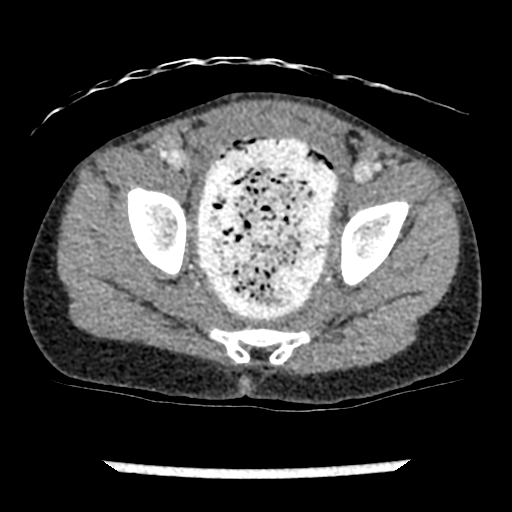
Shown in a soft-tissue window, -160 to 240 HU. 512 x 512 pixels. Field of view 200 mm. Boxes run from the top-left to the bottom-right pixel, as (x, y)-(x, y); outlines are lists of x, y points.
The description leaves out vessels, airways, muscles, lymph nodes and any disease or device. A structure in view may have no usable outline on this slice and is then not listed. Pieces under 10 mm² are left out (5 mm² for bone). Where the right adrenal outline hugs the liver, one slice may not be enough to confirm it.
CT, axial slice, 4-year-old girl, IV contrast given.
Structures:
| Structure | Location |
|---|---|
| Urinary bladder | outline (260, 112) (290, 114) (326, 129) (344, 144) (347, 159) (341, 163) (326, 146) (315, 139) (282, 129) (268, 128) (238, 133) (222, 140) (205, 153) (196, 151) (187, 141) (187, 135) (201, 126) |
| Rectum | outline (259, 131) (287, 132) (316, 142) (332, 156) (339, 174) (330, 247) (319, 283) (296, 312) (268, 323) (243, 320) (215, 299) (202, 280) (194, 247) (196, 193) (208, 157) (223, 142) |
| Bones | outline (138, 187) (171, 197) (183, 212) (186, 223) (184, 252) (180, 268) (174, 274) (154, 265) (142, 253) (134, 238) (128, 217) (127, 195); outline (214, 329) (226, 332) (247, 329) (267, 329) (288, 333) (305, 332) (308, 335) (309, 340) (294, 347) (290, 355) (282, 363) (274, 364) (270, 361) (270, 356) (282, 345) (281, 342) (269, 345) (252, 345) (239, 339) (237, 344) (247, 353) (249, 360) (247, 362) (237, 362) (228, 354) (226, 346) (211, 336) (211, 332); outline (395, 201) (405, 202) (408, 209) (393, 245) (375, 269) (355, 284) (347, 283) (341, 270) (341, 238) (344, 228) (359, 211) |
| Skin surface | outline (251, 90) (311, 96) (335, 104) (430, 157) (451, 176) (465, 202) (475, 233) (481, 272) (481, 307) (468, 349) (449, 369) (381, 395) (333, 404) (299, 405) (262, 400) (190, 399) (95, 384) (62, 373) (42, 354) (26, 320) (24, 278) (40, 224) (71, 171) (94, 150) (126, 132) (220, 96) |